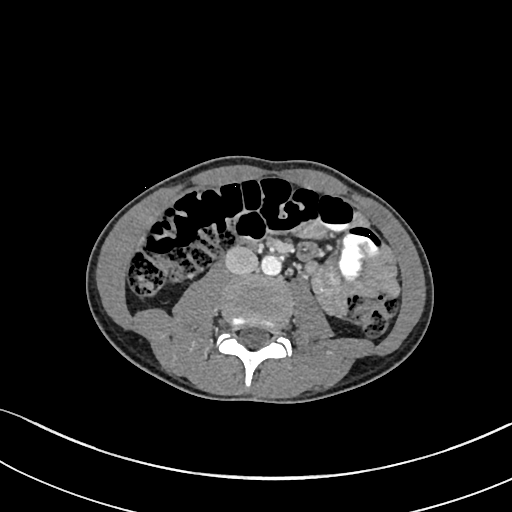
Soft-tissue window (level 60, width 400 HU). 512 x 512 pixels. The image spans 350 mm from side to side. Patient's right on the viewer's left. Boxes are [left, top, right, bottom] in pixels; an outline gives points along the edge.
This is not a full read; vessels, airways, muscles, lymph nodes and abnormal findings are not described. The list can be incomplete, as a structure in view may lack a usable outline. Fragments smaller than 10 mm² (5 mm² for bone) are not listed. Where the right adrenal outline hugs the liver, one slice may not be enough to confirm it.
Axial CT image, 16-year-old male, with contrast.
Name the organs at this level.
Large intestine and small intestine.
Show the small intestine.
Outline 269,175 279,176 297,186 339,195 363,213 395,255 400,294 395,296 378,289 372,299 359,292 349,292 344,297 344,317 337,319 318,303 304,270 308,261 323,262 330,256 338,245 336,237 294,238 286,243 259,241 252,246 242,244 235,231 235,219 262,207 259,180.
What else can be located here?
Large intestine: outline 250,179 257,180 259,184 261,204 258,209 244,211 234,218 233,229 237,239 234,246 199,274 168,283 151,297 139,297 133,293 126,283 128,262 167,206 183,192 195,187; outline 379,291 384,291 395,298 399,303 399,307 396,314 390,319 386,331 378,338 373,339 368,337 362,331 361,325 354,323 349,319 346,310 346,297 350,294 359,294 370,300 375,300
Skeleton: outline 224,333 229,334 229,337 227,338 228,339 234,339 249,352 256,352 272,342 278,343 279,342 277,339 279,337 283,337 286,338 290,343 291,354 286,354 281,358 266,358 262,360 254,369 249,385 246,385 245,367 241,359 236,355 223,353 219,350 219,344 217,340; [233, 318, 243, 324]
Outer skin contour: outline 226,156 306,160 324,164 376,194 406,222 429,264 433,306 423,336 404,360 372,381 320,399 298,403 224,401 193,395 158,379 133,364 110,343 92,315 86,293 88,260 99,235 121,208 153,185 207,160